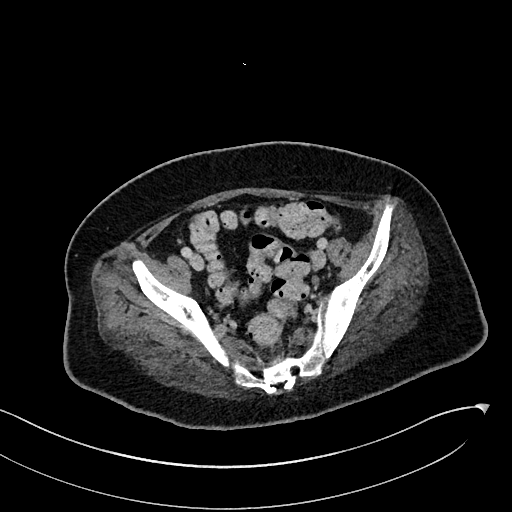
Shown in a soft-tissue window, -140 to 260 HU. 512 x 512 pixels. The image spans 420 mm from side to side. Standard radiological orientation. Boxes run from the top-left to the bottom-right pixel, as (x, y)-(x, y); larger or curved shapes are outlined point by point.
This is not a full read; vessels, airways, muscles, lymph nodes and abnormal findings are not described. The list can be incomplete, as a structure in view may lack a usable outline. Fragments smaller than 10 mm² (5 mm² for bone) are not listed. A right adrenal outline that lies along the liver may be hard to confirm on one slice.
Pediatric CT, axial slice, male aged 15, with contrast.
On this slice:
| Organ or tissue | Where |
|---|---|
| Large bowel | outline (309, 199) (323, 202) (330, 214) (339, 215) (342, 223) (339, 231) (327, 228) (315, 238) (295, 240) (278, 227) (266, 228) (254, 222) (246, 226) (240, 221) (235, 229) (222, 226) (217, 232) (217, 243) (225, 261) (244, 283) (248, 277) (245, 269) (249, 257) (248, 238) (255, 232) (266, 232) (296, 251) (307, 253) (310, 258) (310, 270) (304, 280) (310, 287) (309, 294) (298, 304) (294, 318) (282, 325) (277, 341) (268, 347) (260, 347) (247, 336) (246, 324) (266, 310) (271, 296) (270, 285) (266, 283) (261, 296) (244, 307) (218, 301) (207, 281) (206, 260) (189, 240) (188, 221) (194, 214) (205, 210) (214, 210) (218, 214) (232, 209) (238, 213) (243, 208) (258, 204) (282, 206) (291, 201) |
| Bone | outline (138, 260) (144, 264) (160, 283) (191, 298) (197, 303) (227, 358) (227, 365) (217, 360) (189, 329) (158, 307) (142, 291) (132, 268) (133, 263); outline (386, 206) (391, 208) (386, 252) (359, 293) (351, 319) (338, 344) (328, 357) (324, 351) (321, 352) (320, 372) (302, 376) (300, 367) (292, 365) (289, 373) (295, 377) (293, 385) (286, 389) (286, 379) (273, 382) (269, 385) (274, 387) (275, 391) (271, 393) (258, 386) (239, 385) (236, 382) (236, 364) (259, 379) (264, 377) (265, 369) (287, 358) (301, 358) (312, 347) (319, 328) (318, 313) (321, 331) (324, 332) (325, 315) (332, 292) (353, 277) (369, 257) |
| Body surface (skin) | outline (273, 141) (339, 148) (388, 162) (414, 176) (437, 201) (471, 275) (487, 325) (482, 345) (457, 363) (378, 395) (310, 419) (263, 427) (223, 430) (181, 427) (133, 411) (75, 383) (68, 375) (63, 360) (68, 313) (64, 264) (72, 236) (88, 213) (127, 181) (169, 160) (207, 150) |